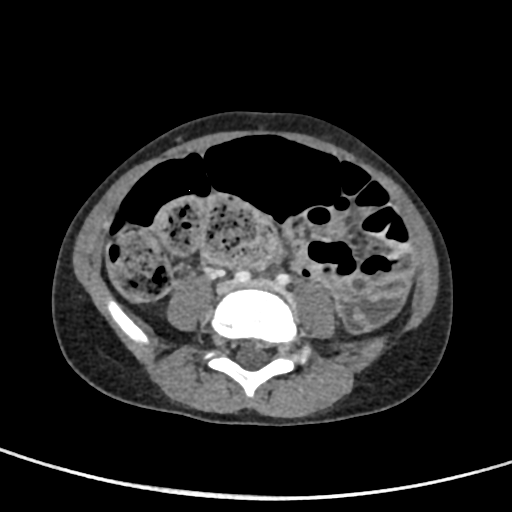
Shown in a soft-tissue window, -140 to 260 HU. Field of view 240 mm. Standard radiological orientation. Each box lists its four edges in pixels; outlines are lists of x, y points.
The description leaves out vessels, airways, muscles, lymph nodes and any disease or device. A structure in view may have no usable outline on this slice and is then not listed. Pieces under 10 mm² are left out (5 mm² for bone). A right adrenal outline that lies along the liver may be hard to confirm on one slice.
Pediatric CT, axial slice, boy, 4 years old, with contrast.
On this slice:
The large bowel is at outline (254, 133) (287, 136) (331, 152) (339, 159) (341, 192) (338, 198) (329, 207) (310, 207) (289, 227) (303, 241) (303, 258) (316, 276) (307, 279) (289, 267) (294, 258) (292, 244) (278, 225) (277, 233) (286, 251) (278, 265) (272, 264) (263, 270) (243, 269) (211, 263) (197, 251) (180, 257) (164, 248) (173, 273) (169, 291) (148, 303) (126, 299) (109, 277) (105, 241) (110, 222) (119, 214) (119, 204) (127, 190) (147, 169) (161, 160). The small bowel is at outline (343, 158) (360, 165) (385, 186) (408, 227) (414, 251) (413, 274) (403, 305) (391, 319) (365, 333) (352, 333) (344, 327) (334, 298) (305, 257) (311, 232) (303, 215) (315, 207) (331, 208) (340, 198). The bone is at outline (111, 301) (114, 302) (123, 313) (141, 330) (145, 335) (147, 341) (137, 341) (129, 336) (122, 329) (112, 316) (108, 308) (108, 305); outline (220, 357) (229, 359) (242, 369) (247, 371) (257, 371) (279, 358) (291, 360) (293, 363) (293, 368) (287, 372) (276, 374) (268, 378) (254, 390) (251, 396) (249, 396) (246, 394) (244, 388) (231, 376) (223, 371) (214, 369) (208, 364) (214, 358); outline (236, 291) (258, 291) (277, 296) (291, 312) (296, 329) (293, 338) (287, 342) (269, 342) (254, 337) (230, 338) (216, 331) (212, 325) (215, 311) (228, 294). The body surface (skin) is at outline (230, 111) (297, 113) (338, 126) (386, 161) (415, 191) (433, 217) (443, 237) (451, 267) (451, 326) (447, 344) (433, 373) (415, 393) (400, 403) (369, 415) (322, 424) (281, 427) (214, 424) (110, 397) (80, 377) (64, 357) (52, 320) (52, 282) (62, 241) (79, 209) (116, 168) (154, 139) (191, 120).